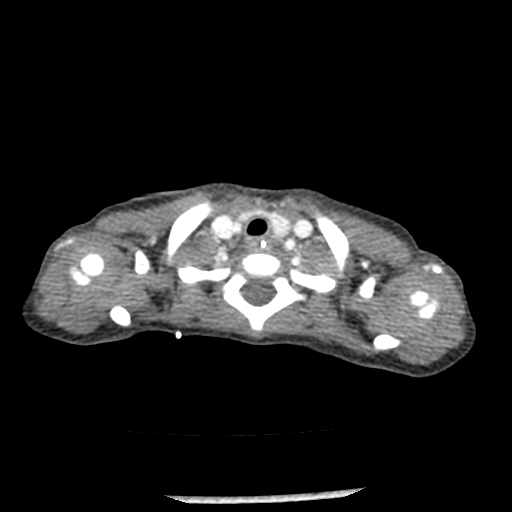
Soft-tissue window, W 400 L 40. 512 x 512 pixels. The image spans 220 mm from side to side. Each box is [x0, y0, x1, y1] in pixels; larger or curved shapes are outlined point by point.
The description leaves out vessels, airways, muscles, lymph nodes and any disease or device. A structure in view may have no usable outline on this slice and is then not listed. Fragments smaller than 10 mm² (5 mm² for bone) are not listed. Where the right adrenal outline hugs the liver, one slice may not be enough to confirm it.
Axial CT, boy under 2 years old, with intravenous contrast.
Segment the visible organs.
| Organ or tissue | Where |
|---|---|
| Spinal canal | [241, 278, 275, 305] |
| Esophagus | [243, 238, 272, 251] |
| Bones | outline 89,254 97,254 102,259 103,267 98,274 88,275 87,277 89,281 87,283 80,284 73,277 72,271 75,269 83,275 86,275 87,274 82,269 81,261; [110, 306, 129, 325]; [135, 251, 148, 274]; outline 203,203 206,203 210,208 207,215 195,225 187,234 185,239 170,255 168,253 169,237 174,222 190,208; [178, 266, 229, 283]; outline 236,274 241,275 245,280 238,290 239,294 252,306 263,306 275,297 277,290 273,282 279,277 285,278 288,284 297,294 301,295 302,298 296,299 274,312 265,319 260,329 254,329 248,318 224,299 223,288 225,284; [242, 254, 279, 275]; outline 291,270 297,270 303,274 313,276 323,274 331,278 335,282 335,284 330,290 325,292 319,292 313,288 295,282 291,277; outline 320,217 330,220 346,237 348,243 348,250 341,269 338,266 334,254 319,227 318,218; [360, 278, 374, 298]; [374, 334, 399, 349]; [411, 291, 436, 317] |
| Skin surface | outline 212,182 259,188 305,188 396,222 457,275 475,328 469,350 442,371 429,375 404,375 357,365 292,345 258,345 218,337 168,333 143,333 117,341 84,345 54,339 30,325 24,313 27,295 48,249 67,230 105,208 139,194 |